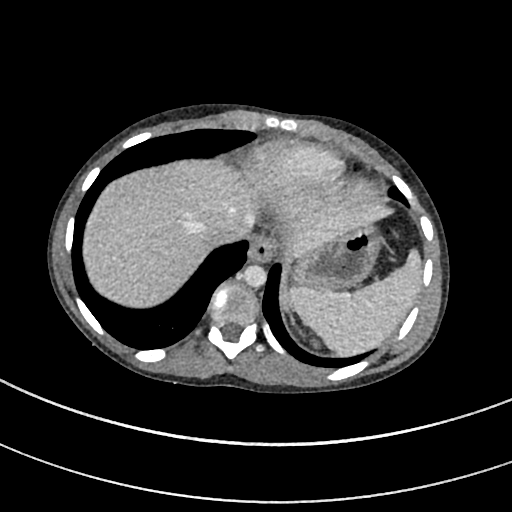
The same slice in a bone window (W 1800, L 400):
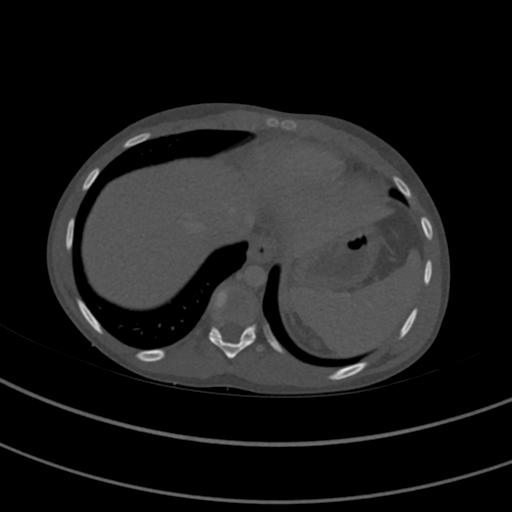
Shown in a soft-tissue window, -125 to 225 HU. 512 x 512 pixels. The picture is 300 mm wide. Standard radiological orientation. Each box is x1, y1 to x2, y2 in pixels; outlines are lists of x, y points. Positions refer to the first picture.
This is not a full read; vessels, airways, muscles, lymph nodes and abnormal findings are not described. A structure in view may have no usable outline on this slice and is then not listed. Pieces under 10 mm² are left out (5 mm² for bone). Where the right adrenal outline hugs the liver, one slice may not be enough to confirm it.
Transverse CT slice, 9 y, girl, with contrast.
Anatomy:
| Structure | Location |
|---|---|
| Spinal canal | x1=221 y1=322 x2=241 y2=340 |
| Right lung | outline [193, 130, 239, 130, 249, 133, 251, 138, 208, 157, 178, 157, 132, 169, 108, 181, 97, 194, 81, 232, 79, 249, 87, 283, 98, 296, 116, 306, 128, 310, 151, 310, 169, 302, 215, 250, 245, 242, 245, 260, 216, 285, 197, 322, 180, 339, 152, 349, 133, 347, 102, 326, 76, 286, 72, 266, 76, 215, 90, 187, 117, 156, 147, 140] |
| Left lung | outline [275, 265, 279, 267, 277, 308, 279, 310, 281, 323, 287, 335, 304, 352, 318, 358, 340, 359, 357, 357, 355, 362, 334, 367, 307, 363, 295, 357, 276, 338, 262, 310, 262, 301, 266, 290, 268, 275, 272, 267]; x1=389 y1=189 x2=403 y2=201 |
| Heart | outline [274, 138, 302, 138, 331, 146, 341, 155, 341, 173, 336, 178, 326, 181, 286, 185, 280, 188, 267, 204, 259, 203, 241, 168, 241, 161, 252, 147] |
| Esophagus | x1=248 y1=236 x2=273 y2=263 |
| Liver | outline [188, 160, 224, 160, 242, 174, 255, 204, 255, 218, 250, 230, 239, 239, 211, 248, 185, 283, 160, 303, 138, 308, 105, 297, 92, 283, 83, 258, 84, 231, 94, 205, 107, 186, 120, 178, 146, 168]; outline [339, 181, 359, 181, 374, 187, 388, 200, 389, 212, 335, 235, 300, 255, 290, 257, 284, 227, 272, 210, 276, 196, 286, 188] |
| Spleen | outline [413, 249, 417, 251, 421, 264, 419, 293, 400, 324, 377, 345, 340, 355, 299, 316, 289, 291, 291, 286, 330, 293, 357, 290, 379, 282, 398, 269] |
| Stomach | outline [371, 224, 379, 236, 379, 246, 374, 265, 361, 283, 346, 289, 330, 289, 295, 280, 292, 269, 300, 257, 343, 234] |
| Left adrenal gland | x1=282 y1=289 x2=295 y2=326 |
| Left kidney | x1=298 y1=328 x2=320 y2=349 |
| Bones | x1=65 y1=218 x2=73 y2=249; outline [77, 300, 80, 300, 84, 304, 97, 321, 102, 333, 96, 331, 85, 319, 80, 311]; x1=82 y1=168 x2=99 y2=190; x1=123 y1=132 x2=150 y2=147; x1=136 y1=349 x2=164 y2=362; outline [253, 324, 255, 325, 254, 340, 232, 358, 229, 358, 218, 346, 212, 343, 208, 337, 212, 327, 215, 327, 219, 331, 222, 339, 225, 342, 237, 343, 240, 339, 242, 332, 248, 326]; x1=215 y1=290 x2=226 y2=307; x1=264 y1=325 x2=282 y2=352; x1=266 y1=118 x2=278 y2=125; x1=281 y1=120 x2=296 y2=129; outline [360, 362, 367, 363, 360, 371, 351, 376, 337, 380, 330, 379, 328, 377, 341, 368, 357, 364]; x1=393 y1=176 x2=411 y2=198; x1=399 y1=308 x2=417 y2=338; x1=420 y1=216 x2=432 y2=240; x1=423 y1=260 x2=432 y2=285 |
| Skin surface | outline [212, 103, 243, 104, 344, 120, 378, 137, 411, 167, 438, 213, 449, 261, 449, 287, 441, 323, 429, 346, 411, 364, 375, 383, 326, 393, 258, 393, 225, 387, 178, 385, 151, 379, 124, 367, 99, 349, 73, 322, 56, 296, 47, 259, 52, 219, 67, 187, 95, 153, 132, 124, 173, 108] |